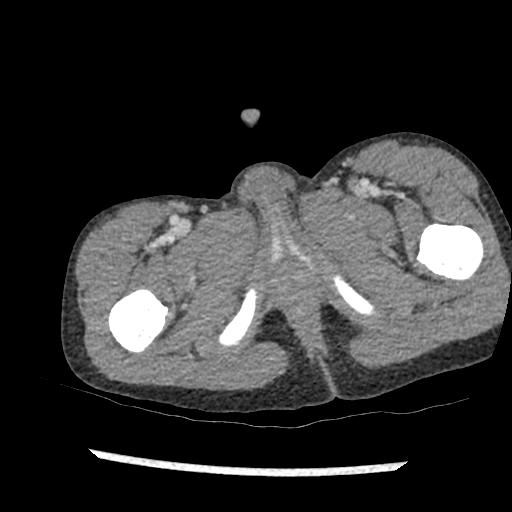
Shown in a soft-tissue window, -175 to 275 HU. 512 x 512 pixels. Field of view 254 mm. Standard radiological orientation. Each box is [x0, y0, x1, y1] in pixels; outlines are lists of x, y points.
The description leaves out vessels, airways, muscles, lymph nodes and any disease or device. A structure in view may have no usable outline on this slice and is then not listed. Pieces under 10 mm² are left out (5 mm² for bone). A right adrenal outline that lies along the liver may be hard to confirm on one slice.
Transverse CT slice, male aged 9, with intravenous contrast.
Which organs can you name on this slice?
Rectum, upper right femur and upper left femur.
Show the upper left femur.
Outline 430,224 462,225 476,232 482,244 482,258 469,277 456,279 439,275 429,270 418,260 416,255 420,238 423,230; area 7.3 cm².
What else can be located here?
- Rectum: [286, 294, 315, 322]; area 1.7 cm²
- Upper right femur: outline 140,289 149,290 167,308 167,311 165,323 154,339 144,349 132,351 119,343 112,334 109,326 109,313 116,302; area 6.5 cm²
- Remaining bones: outline 251,289 255,292 256,296 255,307 253,316 245,333 234,344 225,345 221,343 219,340 220,335 238,313 246,297 246,294; outline 336,276 338,276 341,280 372,306 371,312 369,314 357,311 344,299 338,291 335,284 334,278
- Body surface (skin): outline 399,132 431,136 460,151 481,172 510,219 510,302 495,343 483,359 376,397 251,413 205,413 131,399 96,389 74,373 62,346 64,280 74,244 83,228 97,214 116,204 150,196 216,196 246,168 264,162 312,172 357,142